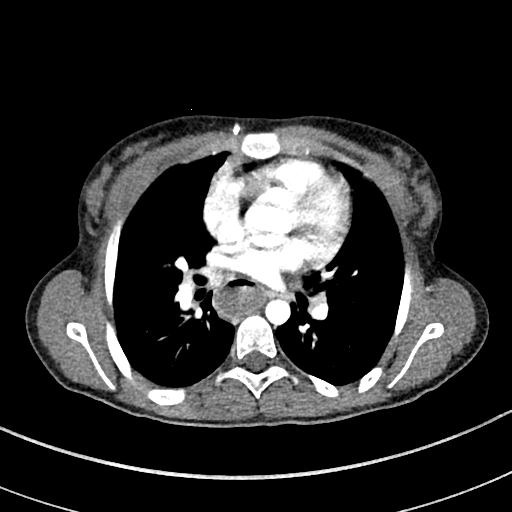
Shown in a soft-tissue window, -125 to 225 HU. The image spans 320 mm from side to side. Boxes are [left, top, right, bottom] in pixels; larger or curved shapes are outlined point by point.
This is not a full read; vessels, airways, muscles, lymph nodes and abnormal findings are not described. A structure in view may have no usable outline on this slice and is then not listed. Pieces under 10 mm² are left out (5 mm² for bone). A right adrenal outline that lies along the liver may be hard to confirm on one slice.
Axial CT, 9-year-old female, contrast given.
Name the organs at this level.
Vertebral canal, right lung, left lung, heart, esophagus, right breast and left breast.
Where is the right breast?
Outline 161,135 163,137 154,146 144,153 135,155 127,160 110,176 105,188 101,207 101,227 98,235 93,236 88,231 85,221 85,193 87,187 98,175 100,169 115,158 128,144.
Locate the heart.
Outline 278,156 300,157 329,166 345,179 349,187 351,209 343,239 326,263 307,271 271,271 231,257 218,247 204,219 206,199 222,175 230,169 235,177 248,175.
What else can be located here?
Vertebral canal: [246, 352, 265, 371]
Right lung: outline 222,153 225,158 209,179 201,208 201,223 211,241 203,262 199,266 191,266 186,256 180,253 156,268 160,272 173,267 181,273 172,301 177,305 178,317 182,319 156,341 167,339 190,320 205,321 209,331 212,313 222,324 233,327 233,336 227,354 210,373 188,385 165,385 139,371 130,362 118,338 114,283 120,239 132,212 162,175 173,168 182,168 with a hole 183,341 188,341 190,348 186,353 184,347 174,363 173,355
Left lung: outline 342,166 355,172 382,198 397,233 403,279 393,330 377,360 356,379 331,383 297,365 282,348 276,331 289,320 293,311 300,316 303,314 306,319 297,324 303,343 310,322 322,322 328,317 330,306 326,293 329,289 308,287 307,280 317,275 317,283 323,284 336,277 340,265 331,268 328,265 344,245 352,227 354,187 342,172 with a hole 313,330 318,336 319,342 312,351 310,347
Esophagus: [213, 276, 266, 319]
Left breast: outline 384,141 399,146 414,160 426,165 429,169 433,189 438,200 438,208 432,226 429,232 424,236 417,236 414,234 422,216 421,204 411,189 409,177 395,165 394,153 391,150 383,149 381,147 381,144
Bone: outline 70,322 79,323 84,327 89,347 102,371 113,385 114,387 112,389 99,374 86,348 79,341 71,338 67,334 66,328; outline 118,226 119,235 117,242 113,280 111,286 111,300 109,301 106,295 105,287 105,260 108,243 111,236 116,233 116,228; outline 108,325 113,330 115,337 127,360 129,365 130,378 122,373 110,353 107,343; [148, 389, 184, 405]; outline 274,366 282,368 287,374 269,383 260,391 259,397 256,397 254,393 239,379 222,376 236,367 257,375 267,371; [237, 316, 275, 358]; [242, 134, 279, 158]; outline 310,376 323,380 332,385 337,390 337,395 326,396 320,393 317,390; outline 374,368 380,369 381,373 379,377 371,387 361,392 359,390 359,386 362,378; outline 432,323 440,323 443,326 442,333 438,337 427,339 417,348 407,369 396,382 391,387 389,387 388,386 402,370 425,328; outline 406,274 409,278 409,284 411,289 409,305 406,319 399,332 396,333 396,321 398,317
Body surface (skin): outline 189,114 267,118 333,116 381,128 413,146 431,166 441,190 443,214 436,242 437,253 446,265 471,284 487,308 487,334 474,356 438,388 410,403 317,425 255,428 169,425 127,415 57,381 30,342 26,307 37,284 76,242 77,204 84,180 99,158 128,134 160,120